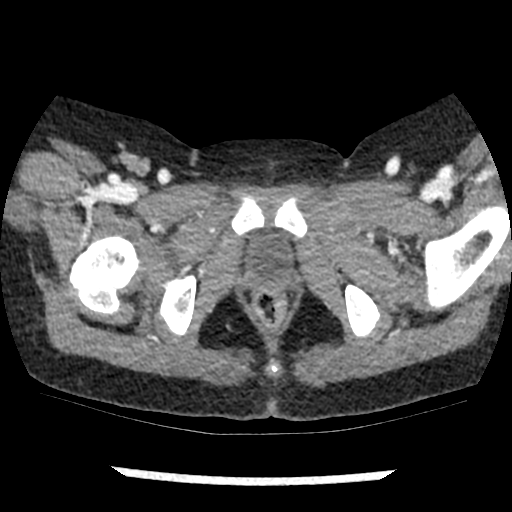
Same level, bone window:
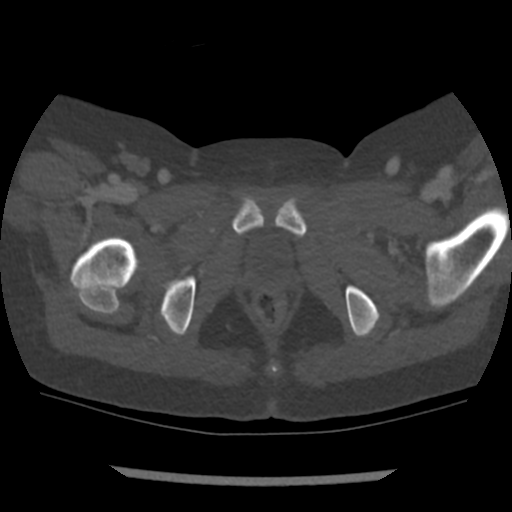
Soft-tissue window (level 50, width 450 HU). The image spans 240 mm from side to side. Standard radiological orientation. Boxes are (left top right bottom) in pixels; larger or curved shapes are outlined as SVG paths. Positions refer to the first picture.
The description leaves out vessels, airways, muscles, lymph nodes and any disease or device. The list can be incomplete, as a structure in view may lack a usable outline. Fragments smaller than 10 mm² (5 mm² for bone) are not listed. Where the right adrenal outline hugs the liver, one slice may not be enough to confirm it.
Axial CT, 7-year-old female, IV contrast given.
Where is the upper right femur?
Outline M108 237L128 240L133 245L138 261L128 283L115 292L118 307L111 314L101 313L88 307L69 281L70 269L75 259L92 243Z; area 8.1 cm².
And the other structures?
Bladder: outline M259 234H278L289 244L293 261L290 268L282 275L270 278L261 277L247 270L245 265L246 253L253 239Z; area 3.8 cm²
Rectum: outline M263 289L269 291L281 290L285 294L287 301V308L285 314L277 328L273 330L266 327L260 321L252 309L251 305L254 295Z; area 2.5 cm²
Upper left femur: outline M498 206L506 211L508 227L505 237L492 257L456 298L443 305L431 303L425 267L427 243L457 234L473 218Z; area 10.3 cm²
Remaining bones: outline M187 276H193L195 278L196 285L194 306L189 325L186 331L180 335L174 333L168 327L160 314V307L166 290L163 285L172 280L183 279Z; outline M248 196L255 201V203L261 210V213L264 217V222L263 225L260 227H254L241 234H238L233 229L231 223L241 207L243 198Z; (271 365 277 371); outline M290 198L295 199V206L302 215L307 226L306 232L301 237L297 236L283 227L277 226L274 223V219L278 209L285 201Z; outline M348 285L355 286L363 291L372 300L379 312V318L374 327L368 334L364 336H357L353 332L347 317L345 289Z
Body surface (skin): outline M66 98L146 120L197 146L237 139L293 138L339 150L352 148L380 128L433 102L441 99L455 101L466 112L483 140L510 207V301L483 370L471 384L451 393L378 413L311 422L236 421L138 411L84 399L44 384L27 367L1 301V208L36 126L55 102Z